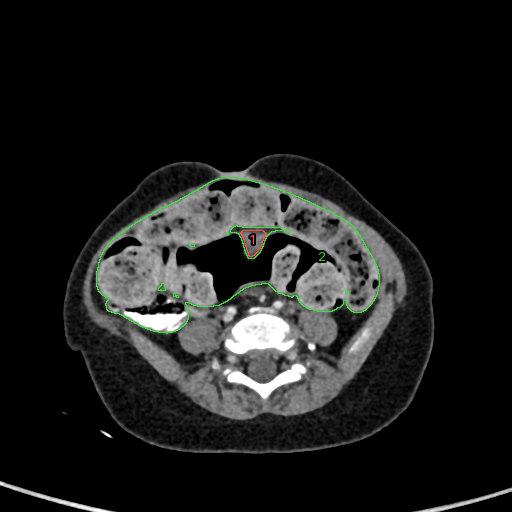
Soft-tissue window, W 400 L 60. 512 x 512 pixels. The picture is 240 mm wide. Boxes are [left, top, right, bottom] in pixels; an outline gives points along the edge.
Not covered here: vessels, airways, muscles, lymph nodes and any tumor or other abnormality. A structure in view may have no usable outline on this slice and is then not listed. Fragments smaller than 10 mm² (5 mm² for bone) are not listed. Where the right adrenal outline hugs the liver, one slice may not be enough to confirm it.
Axial CT, male, 3 years old, with contrast.
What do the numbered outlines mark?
1: bladder
2: large bowel
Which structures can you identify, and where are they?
| Organ or tissue | Where |
|---|---|
| Small bowel | [188, 305, 210, 318] |
| Large bowel | outline 221,177 243,178 272,186 350,223 378,269 379,286 372,303 361,312 351,311 345,300 332,311 317,311 303,306 295,295 278,293 267,283 262,283 244,288 219,305 197,306 186,302 186,323 167,333 147,329 108,311 105,305 108,298 96,286 96,271 109,242 145,216 with a hole 236,225 282,229 271,231 260,251 249,258 239,234 230,231; area 61.6 cm² |
| Bladder | [240, 230, 266, 256]; area 1.0 cm² |
| Bone | outline 294,364 300,364 305,369 305,371 300,374 299,379 279,385 274,388 266,397 262,397 253,388 243,383 229,381 227,378 228,375 224,373 226,370 229,370 229,373 238,371 255,382 265,384 270,382 281,373 289,370; [226, 313, 293, 353] |
| Body surface (skin) | outline 273,154 304,156 335,170 399,228 420,252 432,280 434,330 431,352 418,389 407,408 381,430 358,441 326,449 265,454 187,453 147,443 114,421 83,362 66,338 63,304 73,265 102,220 142,180 159,168 191,161 223,172 236,172 |